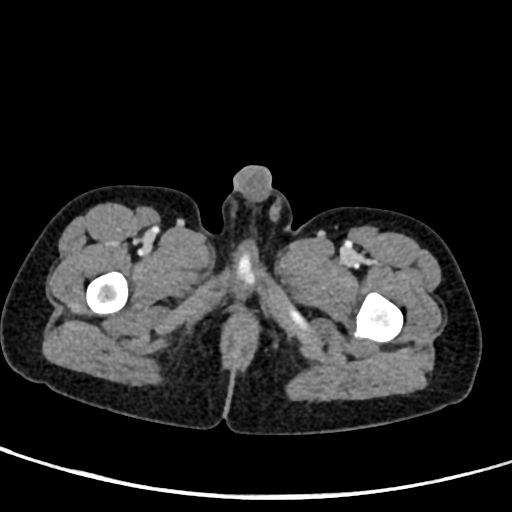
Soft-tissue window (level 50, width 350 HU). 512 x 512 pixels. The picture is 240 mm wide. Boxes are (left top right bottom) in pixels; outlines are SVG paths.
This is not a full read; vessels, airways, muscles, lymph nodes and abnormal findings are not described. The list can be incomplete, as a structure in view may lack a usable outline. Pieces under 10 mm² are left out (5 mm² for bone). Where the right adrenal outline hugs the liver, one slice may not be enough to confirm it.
Axial CT, male aged 4, with contrast.
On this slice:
Right proximal femur at outline M113 272L120 274L125 280L127 286L126 300L120 308L114 311L103 313L97 312L93 310L88 304L86 299V291L89 285L94 280Z; 3.0 cm². Rectum: (232 320 249 348). Left proximal femur: outline M373 292L392 303L400 311L402 316V324L399 331L391 339L386 341H377L368 337H356L354 335L357 329V316L362 304L367 295Z; 3.8 cm². Other bones at (292 312 300 322). The skin surface is at outline M249 167L266 171L293 212L301 218L339 207L381 208L419 220L443 240L467 284L481 330L477 373L470 390L460 401L430 417L385 429L331 437L262 439L245 437L225 429L179 431L122 419L67 401L25 379L1 360V299L44 227L64 205L85 192L105 186H160L185 194L208 220H214L234 179Z.